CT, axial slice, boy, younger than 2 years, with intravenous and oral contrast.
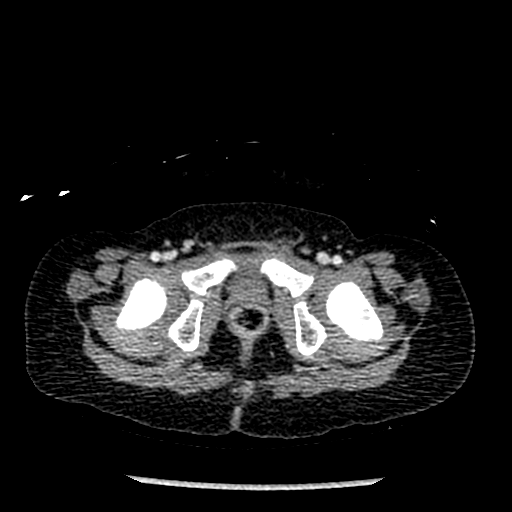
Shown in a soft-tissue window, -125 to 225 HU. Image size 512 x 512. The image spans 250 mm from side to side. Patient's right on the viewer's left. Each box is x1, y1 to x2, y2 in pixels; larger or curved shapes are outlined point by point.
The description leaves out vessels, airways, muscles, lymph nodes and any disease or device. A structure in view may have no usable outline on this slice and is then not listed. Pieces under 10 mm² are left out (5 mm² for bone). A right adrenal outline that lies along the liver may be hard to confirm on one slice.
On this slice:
[{"structure": "right femoral head", "location": ["outline [143, 278, 153, 279, 163, 288, 166, 298, 163, 311, 152, 322, 139, 329, 120, 329, 116, 324, 116, 319, 134, 285, 137, 281]"]},
{"structure": "rectum", "location": ["outline [243, 304, 258, 304, 263, 306, 267, 309, 270, 316, 270, 320, 260, 336, 255, 341, 248, 344, 242, 343, 236, 339, 231, 332, 227, 321, 230, 311, 236, 306]"]},
{"structure": "urinary bladder", "location": ["outline [239, 270, 252, 270, 259, 272, 267, 282, 266, 290, 261, 293, 250, 293, 231, 289, 229, 286, 230, 279, 234, 273]"]},
{"structure": "left femoral head", "location": ["outline [343, 283, 350, 283, 357, 286, 376, 313, 382, 326, 382, 332, 377, 338, 354, 339, 328, 316, 326, 310, 328, 296, 335, 287]"]},
{"structure": "other bones", "location": ["outline [193, 299, 198, 300, 202, 303, 202, 311, 199, 322, 199, 338, 198, 344, 193, 350, 185, 351, 169, 336, 168, 332, 171, 325, 187, 309, 191, 300]", "outline [224, 259, 230, 260, 233, 263, 234, 268, 231, 268, 218, 283, 207, 287, 205, 290, 206, 292, 203, 295, 190, 289, 184, 283, 182, 279, 182, 274, 184, 272, 197, 270, 211, 263]", "outline [271, 259, 283, 262, 296, 271, 307, 276, 311, 276, 313, 278, 312, 282, 299, 295, 294, 297, 287, 287, 277, 285, 270, 279, 265, 272, 261, 270, 262, 264, 266, 260]", "outline [299, 302, 305, 303, 307, 311, 324, 328, 324, 332, 326, 334, 324, 340, 319, 347, 309, 355, 304, 355, 301, 353, 298, 350, 296, 344, 296, 323, 294, 315, 294, 306]"]},
{"structure": "outer skin contour", "location": ["outline [253, 199, 306, 206, 337, 218, 360, 234, 408, 236, 440, 252, 455, 270, 465, 290, 474, 322, 473, 360, 460, 387, 439, 404, 413, 415, 301, 439, 259, 439, 242, 435, 208, 437, 163, 431, 58, 400, 38, 387, 26, 362, 24, 307, 34, 270, 52, 245, 66, 236, 84, 231, 139, 228, 195, 204]"]}]